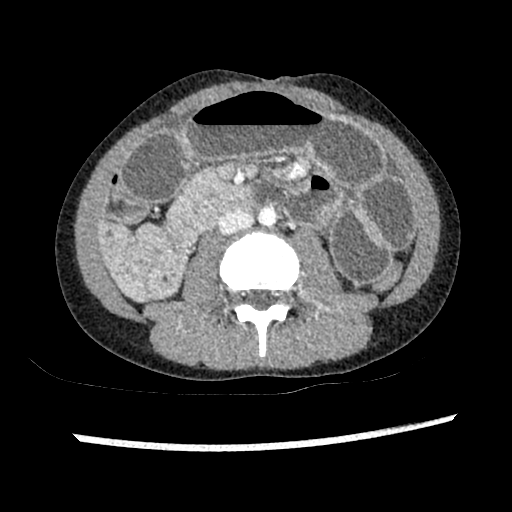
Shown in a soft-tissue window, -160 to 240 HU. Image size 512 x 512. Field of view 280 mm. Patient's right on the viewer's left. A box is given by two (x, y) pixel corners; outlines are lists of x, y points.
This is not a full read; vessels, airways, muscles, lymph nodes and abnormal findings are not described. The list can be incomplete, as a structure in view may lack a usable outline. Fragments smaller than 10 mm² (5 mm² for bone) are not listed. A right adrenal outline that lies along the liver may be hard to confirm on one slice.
Axial CT image, 9-year-old girl, with intravenous contrast.
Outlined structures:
The small intestine is at outline (256, 88) (279, 91) (354, 122) (376, 138) (387, 153) (388, 173) (407, 181) (413, 192) (416, 207) (413, 239) (393, 255) (382, 275) (369, 284) (357, 285) (342, 274) (326, 240) (318, 232) (291, 222) (274, 205) (263, 205) (254, 213) (232, 210) (200, 234) (187, 258) (183, 278) (174, 295) (146, 302) (129, 300) (105, 266) (98, 242) (98, 223) (104, 220) (135, 230) (146, 222) (158, 223) (172, 202) (145, 202) (130, 195) (119, 174) (123, 158) (139, 141) (160, 128) (185, 120) (196, 108). The large intestine is at outline (114, 172) (117, 172) (118, 180) (124, 191) (131, 198) (147, 206) (149, 209) (147, 214) (136, 223) (128, 225) (117, 221) (104, 219) (102, 217) (102, 209) (110, 180); outline (394, 260) (399, 260) (402, 263) (402, 271) (398, 281) (393, 287) (385, 292) (372, 290) (372, 285) (380, 280) (388, 272). Bones: outline (252, 232) (275, 235) (295, 252) (299, 272) (289, 289) (233, 290) (222, 279) (220, 264) (227, 248); outline (242, 304) (248, 304) (259, 311) (266, 310) (270, 306) (275, 304) (282, 304) (288, 307) (285, 318) (283, 320) (280, 321) (277, 319) (272, 319) (268, 323) (266, 328) (266, 350) (265, 355) (263, 356) (260, 356) (259, 354) (259, 340) (255, 324) (249, 320) (240, 322) (237, 318) (235, 308). Skin surface at outline (215, 69) (262, 79) (314, 73) (347, 78) (384, 104) (433, 158) (449, 185) (457, 208) (459, 255) (451, 288) (440, 310) (403, 347) (339, 375) (195, 381) (165, 375) (127, 361) (97, 343) (78, 324) (62, 293) (55, 256) (58, 219) (70, 185) (92, 151) (137, 106) (181, 78).